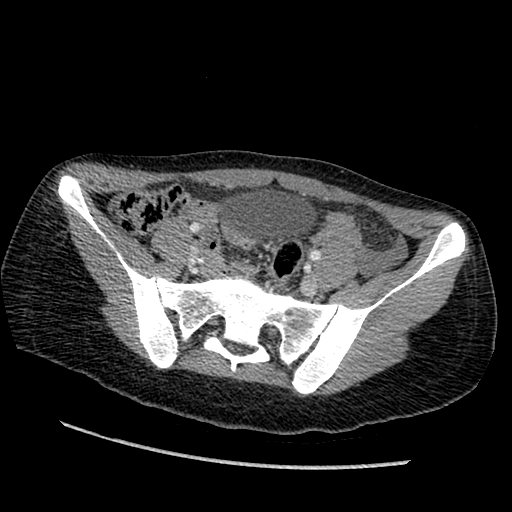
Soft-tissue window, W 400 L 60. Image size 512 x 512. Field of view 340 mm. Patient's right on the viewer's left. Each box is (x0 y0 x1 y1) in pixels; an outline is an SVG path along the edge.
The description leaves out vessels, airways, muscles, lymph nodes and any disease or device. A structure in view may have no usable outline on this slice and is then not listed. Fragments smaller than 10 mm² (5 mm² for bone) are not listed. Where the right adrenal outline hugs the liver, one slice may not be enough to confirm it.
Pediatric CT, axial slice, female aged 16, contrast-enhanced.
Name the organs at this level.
Large bowel, small bowel and bladder.
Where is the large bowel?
Outline M173 182L178 183L189 193L191 197L189 202L184 206L176 207L161 223L143 236H133L111 217L106 209L109 199L119 192L162 190Z; (269 238 304 284).
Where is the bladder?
Outline M257 190H274L307 200L316 214L313 227L306 233L296 236L270 237L245 233L228 223L223 215V201L234 194Z.
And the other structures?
- Small bowel: outline M193 198L209 200L219 204L223 221L254 241L250 251L223 237L219 241L225 264L242 260L251 261L259 267L256 275L224 274L207 277L202 274L199 251L201 226L197 221L178 212L187 206Z; (309 211 361 247)
- Bone: outline M63 176H69L77 181L89 214L99 230L109 240L113 247L97 232L92 225L77 210L62 199L58 193V188L60 180Z; outline M454 222L464 233L463 251L392 292L372 309L335 371L307 393L298 391L292 382L295 372L315 348L320 336L287 363L280 354L282 334L276 325L267 321L259 328L257 343L269 358L254 363L238 362L233 371L228 358L204 347L209 338H217L235 356L252 354L258 347L225 337L226 321L220 313L210 316L184 339L179 313L165 306L164 313L171 324L177 350L169 366L159 367L150 359L140 341L132 281L117 255V252L129 267L148 279L157 276L177 284H193L237 277L266 293L270 291L274 295L289 296L310 304L335 303L361 309L373 305L409 279L429 255L439 233Z
- Body surface (skin): outline M209 150H245L321 160L387 186L442 202L463 213L481 240L497 309L493 348L472 389L431 413L370 425L348 433L270 435L214 427L145 407L22 349L14 338L1 296L0 264L20 216L44 176L65 160L95 152L169 156Z